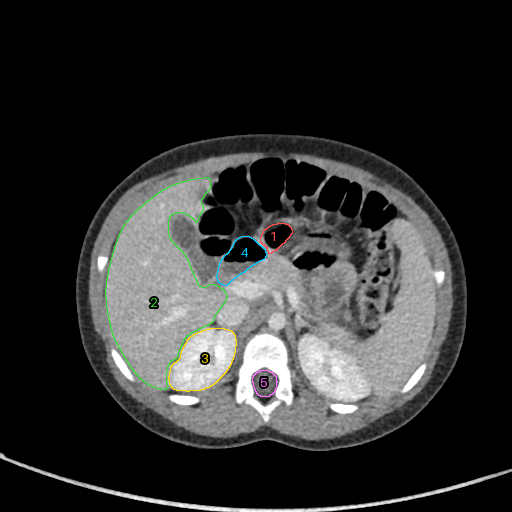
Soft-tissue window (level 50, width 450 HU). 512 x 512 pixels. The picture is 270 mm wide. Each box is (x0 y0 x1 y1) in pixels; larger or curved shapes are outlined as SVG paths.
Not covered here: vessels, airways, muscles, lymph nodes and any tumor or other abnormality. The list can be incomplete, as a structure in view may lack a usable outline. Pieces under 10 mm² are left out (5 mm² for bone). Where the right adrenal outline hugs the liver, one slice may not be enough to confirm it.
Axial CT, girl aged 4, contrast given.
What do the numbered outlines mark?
1: stomach
2: liver
3: right kidney
4: duodenum
5: spinal canal
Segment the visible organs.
- Spinal canal: (252 370 277 396)
- Liver: outline M204 177L210 179L211 186L201 200L203 210L197 222L184 213H174L168 220V233L185 254L198 284L202 287L215 284L227 296L213 321L184 339L177 357L167 367L168 386L160 389L138 377L112 335L105 297L108 268L123 225L139 207L168 186Z; 40.4 cm²
- Gallbladder: outline M176 214H180L186 217L194 224L198 238V249L206 256L213 258L216 262L215 272L212 278L205 284H202L199 281L187 254L172 237L170 224L172 217Z; 4.0 cm²
- Spleen: outline M397 219L409 221L423 241L433 275L435 311L429 341L420 361L396 391L379 396L373 392L369 379L350 351L372 337L396 305L402 275V255L393 237V224Z; 20.1 cm²
- Stomach: (260 223 292 254); 1.9 cm²
- Pancreas: outline M275 254L282 256L297 270L300 276L298 280L294 281L284 288H273L263 283L240 279L253 267L265 261L269 256Z; (318 322 355 349); 5.3 cm²
- Duodenum: outline M241 236H249L253 238L265 249L266 256L264 259L252 265L238 275L227 285H223L219 283L216 278L219 263L223 256L229 251L234 241Z; 4.0 cm²
- Small intestine: outline M303 228L328 230L349 244L356 271V286L348 300L352 314L348 327L328 321L309 320L298 309L300 301L293 285L302 276L291 260L298 252V243L293 236Z; 14.1 cm²
- Large intestine: outline M263 157L289 158L316 165L377 190L396 207L397 213L391 223L394 276L383 317L374 331L361 330L356 314L359 280L368 260V242L362 229L345 215L323 210L270 213L260 207H242L235 216L236 228L231 244L222 255L214 257L199 247L198 224L206 208L203 200L212 188L213 175Z; 35.6 cm²
- Right kidney: outline M209 328H224L234 333L236 345L230 366L209 387L189 391L173 389L168 379L171 365L180 357L181 350L190 336Z; 8.7 cm²
- Left kidney: outline M304 334H312L349 355L363 372L371 392L366 397L356 401H341L318 391L305 375L299 361L298 343Z; 8.8 cm²
- Bones: (98 256 107 269); (112 350 132 379); (170 395 198 405); outline M260 334H270L282 342L286 351V366L290 374V390L292 394L291 402L288 404L281 399L268 414L267 420L252 405L246 403L245 400L238 402L236 399L237 385L240 378L239 371L244 363L246 346L255 336Z with a hole M263 366L275 372L279 377L276 390L278 399L265 407L252 397L253 390L250 381L252 373Z; (331 403 356 414); (402 364 425 391); (434 271 443 282)
- Skin surface: outline M237 134L318 136L368 150L406 172L431 198L449 224L459 247L466 283V316L461 348L451 372L432 399L413 418L390 433L359 445L327 451L301 449L271 441L225 449L190 447L164 439L137 422L115 401L93 370L78 325L76 275L84 237L97 210L122 180L154 156L189 142Z